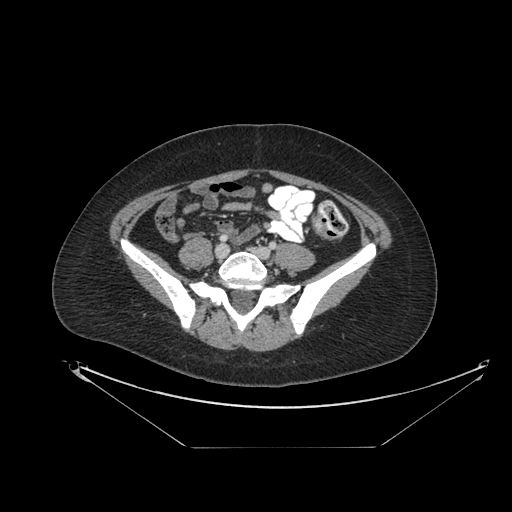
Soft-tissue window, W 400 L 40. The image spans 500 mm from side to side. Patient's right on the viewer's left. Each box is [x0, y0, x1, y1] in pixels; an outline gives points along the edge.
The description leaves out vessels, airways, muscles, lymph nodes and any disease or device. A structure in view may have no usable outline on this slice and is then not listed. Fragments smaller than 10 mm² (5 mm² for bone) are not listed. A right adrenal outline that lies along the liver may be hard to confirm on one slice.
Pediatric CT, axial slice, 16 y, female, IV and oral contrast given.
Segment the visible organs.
Small intestine: outline 175,192 177,193 175,212 156,212 160,204 168,196; [176, 217, 185, 227]; [182, 202, 199, 214]; [182, 232, 202, 239]; outline 230,181 237,182 245,186 254,187 255,194 253,196 236,197 225,195 220,192 216,196 218,201 217,207 213,210 210,210 202,205 204,196 201,194 194,193 189,189 204,184; outline 218,219 231,220 233,222 233,225 238,228 239,234 248,226 254,223 258,226 260,232 250,239 235,245 230,242 229,237 226,233 219,231 215,227 214,221; [221, 202, 251, 211]; [261, 182, 315, 243]
Large intestine: [154, 213, 175, 241]; [310, 200, 349, 240]
Skeleton: outline 123,239 180,282 194,303 193,306 195,309 191,317 189,327 184,327 182,325 180,316 174,309 174,306 162,285 146,268 133,260 122,248 121,241; outline 199,282 203,282 211,287 218,287 222,289 225,292 231,307 241,316 245,316 256,306 261,293 266,288 274,288 278,285 294,287 298,285 299,288 284,301 275,303 273,305 265,305 246,324 245,327 240,330 237,326 237,322 221,302 219,304 214,301 213,302 209,296 202,296 194,291 190,285; [219, 252, 266, 280]; [229, 283, 241, 287]; [246, 284, 260, 289]; outline 369,244 374,245 375,255 358,268 336,280 316,304 310,317 304,324 303,330 300,333 297,333 290,316 298,304 306,286 342,266
Outer skin contour: outline 228,124 295,124 324,132 367,155 400,186 425,227 437,272 437,298 431,322 410,351 390,363 323,381 284,387 238,387 183,375 119,347 77,335 61,323 52,302 54,265 70,229 97,190 126,165 156,146 183,134